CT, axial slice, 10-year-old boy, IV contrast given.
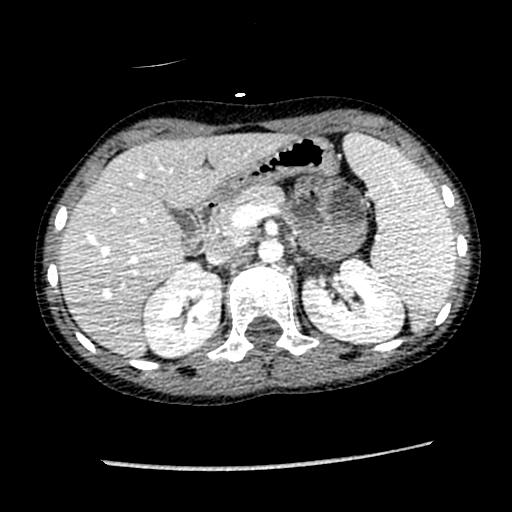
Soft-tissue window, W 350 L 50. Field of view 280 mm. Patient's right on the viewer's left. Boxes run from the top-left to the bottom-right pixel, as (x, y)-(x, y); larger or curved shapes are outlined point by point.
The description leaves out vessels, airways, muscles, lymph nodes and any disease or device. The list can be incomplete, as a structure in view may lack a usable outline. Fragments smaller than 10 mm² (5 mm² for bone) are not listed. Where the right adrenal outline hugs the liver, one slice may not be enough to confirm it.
On this slice:
Spinal canal: (246, 320)-(281, 348). The liver is at outline (266, 133) (291, 134) (293, 137) (230, 174) (193, 206) (167, 206) (168, 215) (181, 237) (183, 256) (142, 302) (140, 319) (144, 354) (123, 356) (90, 337) (76, 322) (64, 298) (58, 273) (58, 252) (69, 214) (103, 169) (123, 151) (143, 143). The gallbladder is at (170, 208)-(195, 235). Spleen at outline (355, 131) (389, 143) (414, 162) (433, 183) (451, 222) (455, 245) (453, 283) (437, 315) (418, 333) (411, 328) (404, 301) (381, 279) (369, 260) (377, 231) (374, 207) (365, 183) (348, 164) (342, 146) (343, 136). Stomach at outline (304, 134) (320, 135) (333, 145) (339, 164) (335, 172) (330, 174) (313, 172) (290, 174) (275, 181) (247, 186) (227, 200) (219, 200) (214, 197) (214, 192) (228, 179). Pancreas: outline (270, 183) (278, 185) (283, 190) (286, 197) (286, 209) (281, 212) (270, 206) (249, 205) (236, 210) (232, 214) (233, 221) (238, 226) (254, 229) (256, 234) (245, 249) (226, 262) (217, 266) (210, 264) (206, 258) (206, 246) (217, 208) (250, 188). Duodenum at outline (205, 201) (213, 201) (216, 204) (210, 223) (208, 236) (204, 247) (200, 253) (197, 255) (188, 255) (185, 251) (185, 243) (188, 239) (195, 236) (199, 230) (199, 223) (195, 214) (195, 209) (199, 204). The small intestine is at outline (302, 176) (341, 179) (357, 188) (365, 205) (367, 228) (364, 240) (353, 252) (333, 260) (309, 255) (300, 246) (291, 224) (290, 198) (296, 180). Right kidney: outline (193, 261) (221, 281) (219, 324) (202, 345) (189, 353) (174, 358) (159, 356) (151, 349) (145, 335) (145, 303) (177, 268). Left kidney at outline (347, 258) (365, 262) (401, 301) (404, 319) (392, 338) (373, 344) (350, 343) (324, 333) (309, 318) (302, 301) (305, 281) (324, 270) (335, 272). Bones at (48, 264)-(57, 285); (55, 207)-(66, 229); (77, 333)-(94, 351); (131, 360)-(156, 370); outline (257, 266) (275, 268) (285, 276) (292, 294) (291, 308) (296, 329) (302, 336) (318, 342) (298, 354) (277, 345) (276, 342) (284, 331) (276, 319) (264, 313) (255, 316) (244, 330) (244, 337) (253, 346) (242, 358) (236, 361) (225, 357) (212, 359) (208, 354) (225, 343) (233, 327) (229, 306) (230, 286) (238, 274); (376, 340)-(400, 350); (436, 304)-(449, 324); (442, 185)-(454, 206); (457, 235)-(466, 256). Skin surface at outline (308, 96) (355, 98) (389, 111) (425, 139) (461, 182) (475, 215) (481, 259) (475, 294) (452, 337) (425, 360) (374, 381) (317, 393) (267, 395) (227, 405) (191, 406) (147, 401) (117, 392) (85, 372) (49, 333) (40, 314) (34, 284) (34, 253) (40, 220) (52, 194) (67, 173) (112, 125) (152, 104) (183, 99) (255, 103).